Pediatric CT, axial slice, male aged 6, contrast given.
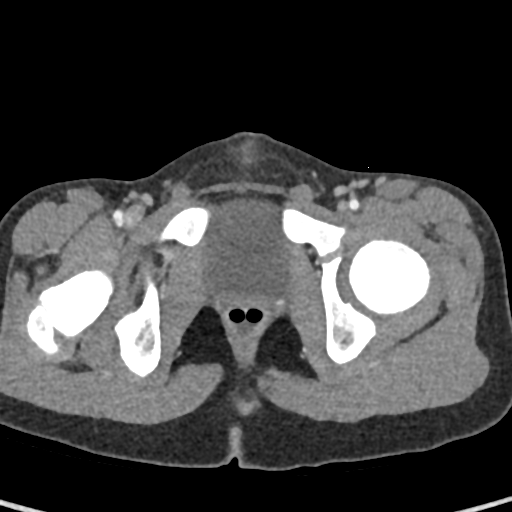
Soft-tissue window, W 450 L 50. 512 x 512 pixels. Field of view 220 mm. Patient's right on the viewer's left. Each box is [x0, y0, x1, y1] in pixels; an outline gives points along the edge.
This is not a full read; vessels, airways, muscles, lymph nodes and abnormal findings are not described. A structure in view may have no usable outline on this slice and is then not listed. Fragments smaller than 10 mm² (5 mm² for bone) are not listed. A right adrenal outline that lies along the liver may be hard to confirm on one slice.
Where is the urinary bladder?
Outline 234,199 269,202 279,209 282,232 291,249 293,262 290,287 279,298 224,297 209,293 203,286 200,261 210,212 220,202.
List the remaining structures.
- Right proximal femur: outline 87,271 100,271 108,277 112,290 107,303 96,317 72,336 54,325 51,340 57,346 57,351 49,353 29,335 28,317 41,304 39,298 41,293
- Rectum: [225, 303, 268, 343]
- Left proximal femur: outline 378,240 394,241 407,246 416,252 427,266 429,280 425,293 405,309 389,313 373,311 360,301 352,288 350,271 356,255 366,244
- Other bones: outline 149,282 154,286 158,298 160,357 157,365 150,372 140,376 133,372 122,359 115,326 123,317 136,311 141,306; [161, 208, 208, 246]; outline 287,209 297,210 314,219 343,228 344,233 340,238 339,246 335,250 321,256 311,243 297,243 292,241 286,235 283,228 283,214; outline 338,256 341,259 336,270 335,286 340,299 369,318 375,326 375,334 361,351 355,357 343,363 334,361 327,353 326,314 321,290 322,264
- Skin surface: outline 242,132 269,136 351,170 434,178 459,188 481,206 495,228 510,272 507,277 511,307 509,415 476,435 426,451 281,471 240,467 194,469 137,463 95,455 1,428 1,213 43,186 76,179 140,177 198,146